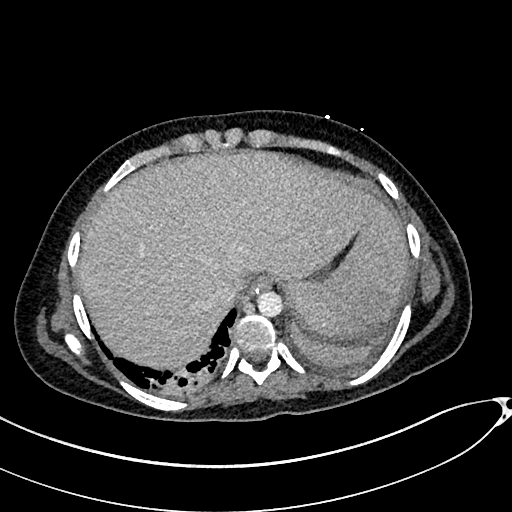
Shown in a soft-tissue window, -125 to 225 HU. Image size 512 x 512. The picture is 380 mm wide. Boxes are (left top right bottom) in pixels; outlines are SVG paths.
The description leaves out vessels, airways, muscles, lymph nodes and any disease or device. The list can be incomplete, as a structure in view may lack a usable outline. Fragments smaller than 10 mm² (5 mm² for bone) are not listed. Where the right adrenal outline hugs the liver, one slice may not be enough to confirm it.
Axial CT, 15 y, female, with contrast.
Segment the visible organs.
- Liver: outline M232 149L284 154L381 200L395 218L407 245L405 279L402 282L398 276L387 237L379 229L364 225L331 260L306 275L287 279L264 272L251 275L237 290L232 307L217 326L206 351L180 369L161 371L122 356L116 357L94 326L77 283L80 250L98 209L113 187L137 170L189 154Z
- Right lung: outline M119 359L130 362L136 366H140L158 372L160 374L159 376L148 377L146 379L148 381L147 385L144 387L140 386L117 367L116 362Z; outline M231 312L234 313V317L233 322L227 328L228 343H214L213 339L216 332L222 322Z
- Esophagus: (244 274 272 298)
- Spinal canal: (247 348 267 364)
- Spleen: outline M364 228L379 233L389 246L400 295L397 305L387 323L367 336L329 339L317 335L298 321L286 302L282 284L297 280L313 281L332 273L348 255Z
- Stomach: outline M336 258H338V261L333 269L312 279H306L309 275L323 268Z
- Bones: (66 334 79 353); (67 233 79 265); outline M75 295H77L81 300L85 312L89 324V337L83 332L79 326L74 312L73 299Z; outline M127 160L133 166V169L111 187L105 190L104 188L106 184L116 172V170L119 169Z; outline M122 382L147 394L167 400L176 401L185 404V406L175 410H163L153 407L140 401L130 394L122 385Z; outline M234 348L238 352L237 358L232 369L223 377V373L230 358V353Z; outline M279 343L283 344L287 348L291 356L302 368V373L294 369L278 350L276 352L277 358L280 362L279 365L273 371L270 372L260 384L249 374L243 372L238 367L241 360L243 359L251 365L254 371L262 372L267 368V364L271 359L272 351Z; outline M249 315L263 316L271 324L274 332L273 345H270L268 347L266 346L272 342V336L268 331V327L260 321L248 320L241 324L242 319Z; outline M407 306L409 307L410 311L409 322L403 339L394 354L388 362L370 378L361 383H350L366 373L379 360L393 337L402 312Z; outline M380 174L385 176L395 186L397 190V197H393L383 186L379 178Z; (407 225 420 257)
- Skin surface: outline M252 110L302 112L351 126L381 145L415 178L455 234L467 265L471 318L459 348L440 363L371 397L316 413L282 414L261 421L178 423L145 419L80 401L45 383L22 355L16 338L14 315L22 281L42 234L70 185L103 151L139 130L178 118Z